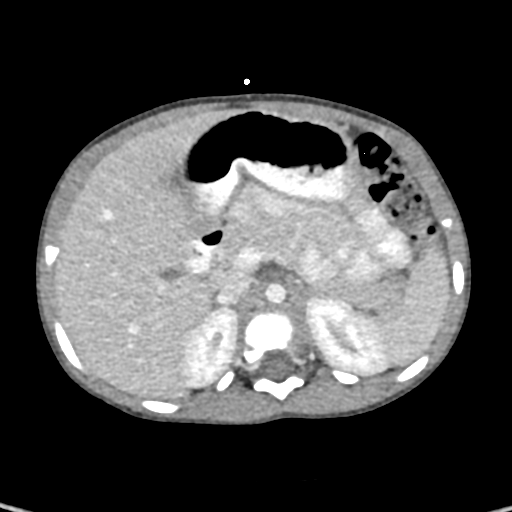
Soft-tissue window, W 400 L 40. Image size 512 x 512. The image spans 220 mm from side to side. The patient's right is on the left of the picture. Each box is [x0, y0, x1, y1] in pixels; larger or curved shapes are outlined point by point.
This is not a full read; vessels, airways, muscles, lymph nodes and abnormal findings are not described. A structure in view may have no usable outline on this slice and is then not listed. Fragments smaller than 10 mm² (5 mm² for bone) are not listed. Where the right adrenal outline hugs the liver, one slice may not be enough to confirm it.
Transverse CT slice, 2-year-old female, contrast given.
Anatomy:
- Liver: outline 226,109 230,110 189,140 176,170 194,215 206,226 183,240 179,252 180,267 211,293 211,303 202,318 185,327 173,342 175,365 186,394 173,399 154,399 126,393 98,377 83,363 60,321 53,278 64,220 91,170 119,143 180,118
- Right kidney: outline 221,306 233,308 238,314 237,343 233,360 227,371 215,382 201,388 188,388 184,385 178,368 176,342 185,330 199,324 214,308
- Stomach: outline 245,108 296,114 334,124 347,138 355,159 356,178 350,197 335,205 313,203 284,195 249,177 234,192 221,221 216,225 205,223 196,214 190,190 179,176 182,158 190,143 204,130
- Duodenum: [182, 226, 226, 277]
- Pancreas: outline 238,221 259,224 282,233 295,248 298,254 298,262 290,265 271,248 266,245 258,244 244,247 237,253 232,265 225,265 222,261 226,236 230,227; [317, 276, 407, 311]
- Small bowel: outline 247,182 291,200 320,207 340,207 355,197 361,197 405,235 413,258 408,266 370,283 361,283 340,274 332,274 322,282 307,283 296,271 301,253 288,234 247,218 226,221 233,198
- Vertebral canal: [260, 350, 296, 381]
- Left kidney: outline 318,296 343,300 372,322 383,340 388,356 388,364 382,372 375,375 359,375 334,367 323,359 314,343 306,318 309,300
- Large bowel: outline 361,129 373,130 384,137 406,160 428,200 441,239 428,240 416,248 410,237 392,224 368,199 350,137
- Spleen: outline 428,243 438,244 443,253 449,281 447,306 439,328 428,346 409,363 397,366 391,361 386,340 374,317 392,310 402,302 410,284 410,270 420,258 422,248
- Bone: [45, 245, 58, 264]; [55, 322, 81, 368]; [143, 401, 177, 413]; [217, 371, 233, 390]; [244, 313, 292, 363]; outline 292,376 300,378 303,381 303,383 300,386 294,387 282,399 276,397 268,391 258,391 254,388 255,383 264,378 275,383 281,383; [333, 370, 357, 383]; [397, 356, 427, 381]; [453, 261, 463, 293]
- Body surface (skin): outline 238,94 304,95 374,114 403,129 422,146 454,199 465,229 470,257 470,292 465,317 455,341 438,366 417,386 387,404 344,417 281,419 245,425 155,421 121,411 91,395 67,374 50,347 37,304 36,251 46,205 68,164 99,134 136,114 187,98